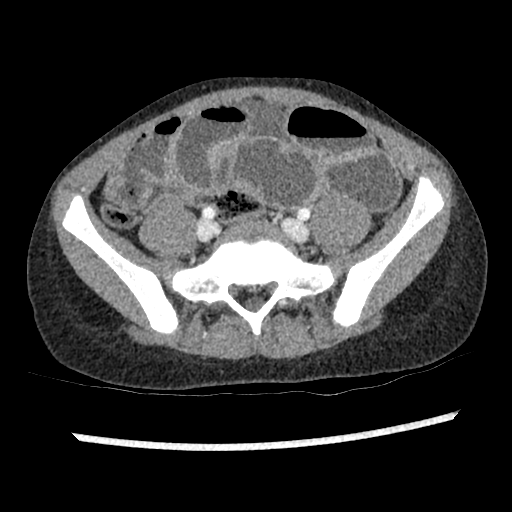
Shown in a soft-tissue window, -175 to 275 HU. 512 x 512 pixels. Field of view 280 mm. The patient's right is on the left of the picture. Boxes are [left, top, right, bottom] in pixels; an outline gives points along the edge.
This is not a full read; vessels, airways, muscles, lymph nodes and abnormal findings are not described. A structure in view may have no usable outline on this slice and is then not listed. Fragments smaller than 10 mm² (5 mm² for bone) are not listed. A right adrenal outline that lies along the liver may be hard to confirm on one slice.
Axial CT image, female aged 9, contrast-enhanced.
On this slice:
- Large bowel: [100, 202, 137, 230]; [192, 186, 265, 223]
- Small bowel: outline 225,102 234,102 246,112 250,118 246,134 253,138 273,137 285,141 288,138 287,111 299,104 328,106 352,116 370,130 397,168 402,182 397,202 386,211 373,212 323,192 298,209 282,210 269,206 235,184 220,190 197,190 190,196 189,204 176,193 157,193 138,211 114,205 104,198 103,189 109,170 143,129 178,112
- Bladder: [241, 99, 286, 139]
- Bone: outline 76,195 83,200 90,221 103,240 122,257 156,276 177,318 177,325 172,332 163,333 152,328 140,303 121,278 87,244 62,225 70,203; outline 239,240 248,244 260,240 277,242 303,262 326,265 334,280 324,290 303,295 297,300 288,296 279,299 263,317 257,335 249,322 227,302 194,301 172,287 172,278 177,271 194,268 208,260 222,244 with a hole 270,281 275,281 277,287 256,312 244,309 228,293 228,286 232,283 262,284; outline 420,177 429,179 440,193 443,206 406,242 386,266 370,290 357,321 348,326 340,324 334,319 333,312 350,268 377,253 399,232 413,206
- Body surface (skin): outline 225,77 298,77 341,86 422,137 448,161 477,214 487,255 481,309 471,333 456,350 428,365 395,373 180,391 138,389 97,381 67,368 50,353 38,332 29,300 27,260 36,220 55,179 82,150 145,106 190,84